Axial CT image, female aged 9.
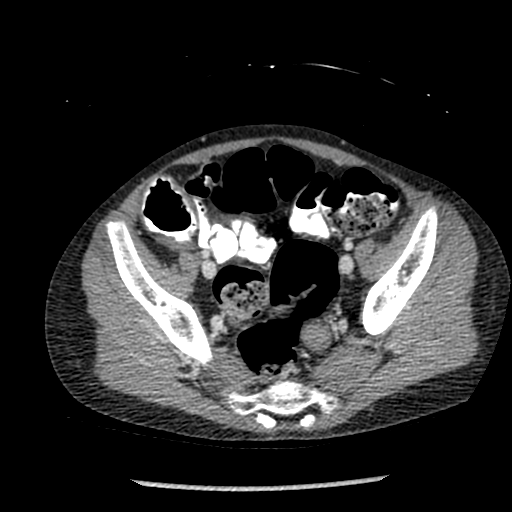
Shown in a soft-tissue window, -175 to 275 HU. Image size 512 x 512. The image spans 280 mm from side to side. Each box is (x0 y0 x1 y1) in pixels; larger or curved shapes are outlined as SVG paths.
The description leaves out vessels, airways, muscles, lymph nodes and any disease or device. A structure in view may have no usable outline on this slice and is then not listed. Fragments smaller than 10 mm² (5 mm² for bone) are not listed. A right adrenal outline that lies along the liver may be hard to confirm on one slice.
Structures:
Small intestine: outline M209 161H217L221 167L219 178L212 186L209 195L202 200L207 209L205 214L209 218V223L219 224L228 229L233 218L252 220L260 234L270 236L276 241V246L265 263H256L242 256H235L217 263L211 252L199 245V221L196 207L182 184L203 163Z; outline M319 170H325L333 176L317 201L320 214L330 234L329 238L326 239L306 233L295 232L291 229L289 224V218L294 201L312 182Z
Large intestine: outline M162 174L170 176L175 181L191 202L196 216L197 226L194 234L179 247H167L158 243L148 233L140 218L139 202L142 192L151 179Z; outline M277 142L298 148L314 159L316 169L311 180L289 203H282L271 213L235 216L219 212L212 203L211 195L222 176L227 157L246 146L265 148Z; outline M292 237L323 242L339 253L341 287L323 314L332 340L321 353H312L301 343L297 371L284 379L262 384L249 374L240 360L235 345L236 329L215 302L211 280L217 269L225 264L251 266L265 275L277 249Z; outline M352 166L367 168L393 185L399 194V206L394 217L380 232L367 237L338 238L332 232L321 210L320 200L331 182Z
Bones: outline M109 222H122L125 225L141 263L152 279L168 293L191 306L211 352V358L205 363L198 362L173 344L126 287L115 262L107 230Z; (230 393 260 402); outline M311 390H315L321 394H324L327 397H331L332 399L327 400L326 403L330 407L334 405V407L327 413V410L324 409L317 401H315L294 413L287 414L277 413L265 408L255 409L245 414H242L235 410L237 408L243 411L250 410L256 404L259 403L266 405L274 404L278 407H285L287 404L292 405L304 403L310 399L309 397L311 395Z; (256 413 275 428); (267 382 301 401); (300 415 314 426); outline M429 206L436 208L435 245L429 267L392 323L382 332L371 334L364 327L362 319L368 292L401 255L417 223Z
Skin surface: outline M258 124L303 126L338 136L443 183L487 224L510 266V298L485 368L463 401L419 419L351 436L296 442H229L184 437L112 419L86 407L64 387L48 353L45 308L56 265L79 228L119 187L170 150L210 132Z